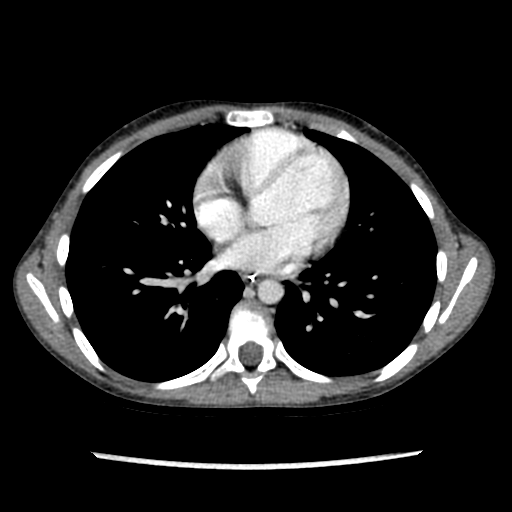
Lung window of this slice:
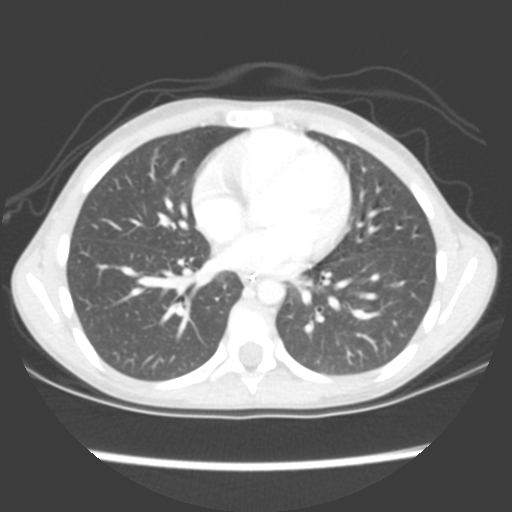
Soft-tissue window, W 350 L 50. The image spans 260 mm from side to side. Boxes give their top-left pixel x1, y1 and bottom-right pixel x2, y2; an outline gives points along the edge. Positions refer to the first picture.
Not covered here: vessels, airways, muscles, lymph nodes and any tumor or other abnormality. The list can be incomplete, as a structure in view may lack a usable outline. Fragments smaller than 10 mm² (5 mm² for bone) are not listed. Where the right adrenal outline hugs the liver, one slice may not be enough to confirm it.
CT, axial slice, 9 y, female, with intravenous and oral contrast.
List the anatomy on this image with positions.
| Label | Position |
|---|---|
| Right lung | outline [208, 124, 243, 130, 205, 160, 193, 185, 191, 206, 195, 226, 211, 247, 210, 257, 195, 272, 185, 268, 181, 275, 168, 272, 164, 278, 143, 276, 137, 281, 144, 286, 174, 288, 180, 294, 190, 284, 202, 286, 219, 272, 229, 270, 235, 272, 243, 284, 241, 296, 229, 312, 225, 333, 215, 352, 204, 363, 188, 373, 163, 381, 135, 379, 101, 359, 78, 320, 66, 281, 72, 228, 87, 194, 123, 156, 152, 138] with a hole [175, 303, 188, 311, 183, 325, 182, 316, 174, 313, 165, 317, 168, 308] |
| Heart | outline [263, 128, 296, 132, 327, 150, 341, 165, 349, 190, 346, 222, 334, 243, 304, 268, 284, 276, 258, 269, 220, 266, 209, 240, 197, 224, 193, 208, 196, 181, 211, 156, 239, 136] |
| Vertebral canal | x1=239 y1=342 x2=262 y2=365 |
| Esophagus | x1=243 y1=271 x2=261 y2=286 |
| Left lung | outline [308, 130, 356, 144, 386, 164, 410, 189, 429, 220, 436, 241, 435, 290, 417, 331, 406, 347, 389, 362, 365, 373, 332, 376, 305, 367, 287, 352, 274, 325, 276, 309, 285, 293, 285, 283, 298, 285, 302, 282, 300, 274, 334, 245, 344, 230, 349, 212, 348, 177, 327, 149, 306, 136] |
| Bone | outline [28, 274, 31, 274, 43, 286, 45, 294, 57, 314, 58, 318, 56, 321, 50, 316, 45, 306, 28, 282]; x1=57 y1=235 x2=68 y2=264; x1=59 y1=287 x2=72 y2=316; outline [74, 329, 79, 330, 85, 337, 93, 349, 97, 357, 97, 361, 102, 368, 101, 369, 95, 366, 80, 349, 74, 337]; outline [118, 153, 119, 155, 115, 161, 89, 189, 84, 191, 83, 187, 92, 173, 106, 160]; outline [221, 344, 225, 349, 225, 357, 205, 378, 200, 381, 176, 388, 163, 389, 158, 386, 164, 382, 185, 376, 198, 369, 204, 365, 217, 352]; outline [239, 310, 248, 311, 262, 319, 267, 329, 266, 337, 273, 344, 271, 356, 275, 365, 265, 371, 260, 371, 258, 366, 263, 358, 263, 346, 254, 340, 249, 339, 239, 345, 237, 349, 237, 358, 242, 365, 243, 370, 240, 372, 234, 370, 221, 370, 213, 376, 230, 357, 228, 343, 232, 333, 231, 323, 234, 315]; x1=226 y1=110 x2=272 y2=126; x1=242 y1=376 x2=261 y2=392; outline [279, 342, 281, 343, 285, 352, 295, 362, 302, 367, 323, 376, 328, 381, 318, 382, 306, 379, 293, 372, 276, 355, 276, 348]; x1=338 y1=130 x2=354 y2=140; outline [411, 345, 415, 345, 416, 350, 409, 361, 389, 377, 382, 380, 377, 380, 377, 378, 381, 375, 382, 370]; x1=412 y1=184 x2=433 y2=217; x1=424 y1=302 x2=439 y2=331; x1=437 y1=252 x2=446 y2=280; outline [472, 258, 475, 258, 476, 260, 476, 267, 473, 275, 470, 280, 463, 286, 455, 300, 451, 311, 446, 319, 441, 323, 439, 320, 440, 316, 450, 304, 460, 284, 464, 271] |
| Body surface (skin) | outline [197, 99, 325, 104, 361, 118, 403, 147, 423, 169, 451, 210, 485, 243, 493, 258, 491, 292, 470, 329, 439, 358, 398, 387, 364, 401, 313, 409, 187, 409, 146, 405, 108, 394, 58, 361, 30, 331, 16, 304, 13, 279, 21, 257, 78, 167, 103, 140, 156, 108] |